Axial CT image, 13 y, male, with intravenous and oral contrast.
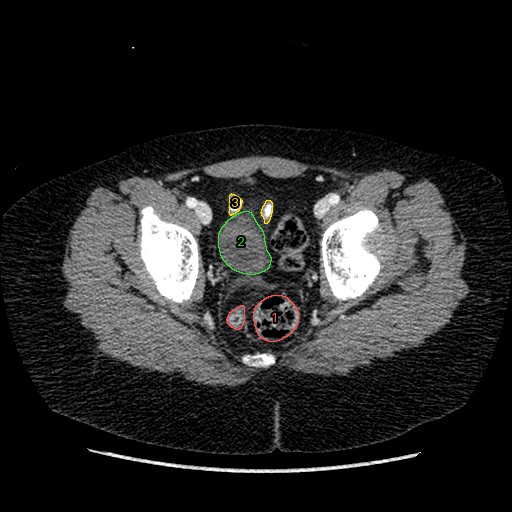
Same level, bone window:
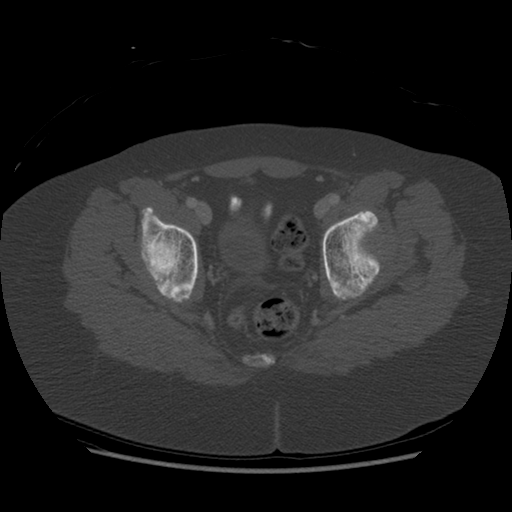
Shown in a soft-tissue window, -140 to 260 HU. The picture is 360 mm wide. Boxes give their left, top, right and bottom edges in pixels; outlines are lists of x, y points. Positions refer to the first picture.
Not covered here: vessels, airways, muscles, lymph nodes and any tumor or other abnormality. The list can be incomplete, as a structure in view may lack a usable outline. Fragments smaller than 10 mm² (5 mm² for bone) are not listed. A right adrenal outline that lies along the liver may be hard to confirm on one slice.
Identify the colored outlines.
1: rectum
2: bladder
3: small bowel
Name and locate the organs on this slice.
Small bowel: outline (231, 193) (238, 196) (242, 200) (242, 202) (239, 210) (230, 215) (228, 212) (229, 195); outline (266, 200) (270, 200) (272, 202) (272, 212) (269, 221) (267, 223) (264, 223) (264, 219) (260, 212). The large bowel is at outline (287, 213) (296, 215) (309, 235) (309, 241) (301, 251) (305, 264) (304, 267) (298, 271) (285, 271) (280, 269) (278, 266) (278, 260) (281, 256) (269, 244) (270, 237) (279, 220). The bladder is at outline (243, 211) (251, 212) (262, 229) (266, 249) (271, 257) (269, 267) (255, 274) (242, 273) (232, 269) (222, 259) (218, 247) (218, 233) (221, 227) (232, 216). The rectum is at outline (240, 305) (244, 306) (244, 321) (241, 328) (235, 329) (227, 323) (226, 319) (229, 312); outline (271, 295) (282, 295) (287, 297) (298, 311) (298, 322) (295, 328) (287, 336) (276, 341) (268, 341) (261, 338) (256, 331) (253, 320) (253, 311) (255, 306) (261, 300). The bone is at outline (148, 206) (162, 221) (186, 229) (196, 242) (198, 273) (188, 299) (177, 302) (162, 295) (146, 269) (141, 257) (140, 244) (142, 210); left=253, top=354, right=273, bottom=364; outline (366, 209) (376, 216) (377, 226) (365, 235) (365, 241) (362, 244) (370, 254) (375, 256) (380, 268) (361, 294) (345, 299) (338, 298) (333, 294) (325, 275) (321, 244) (323, 235) (332, 224). Body surface (skin): outline (240, 124) (335, 128) (371, 134) (424, 152) (472, 162) (497, 179) (510, 217) (510, 294) (487, 363) (470, 394) (457, 409) (395, 439) (358, 449) (321, 454) (268, 453) (253, 457) (224, 457) (130, 441) (65, 417) (48, 404) (20, 354) (1, 294) (1, 219) (7, 210) (37, 186) (143, 142) (180, 132).